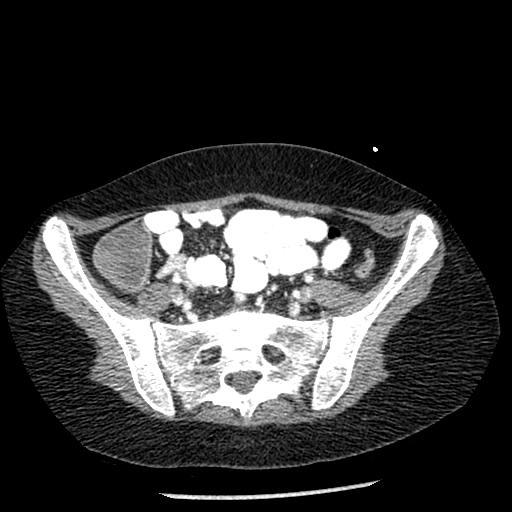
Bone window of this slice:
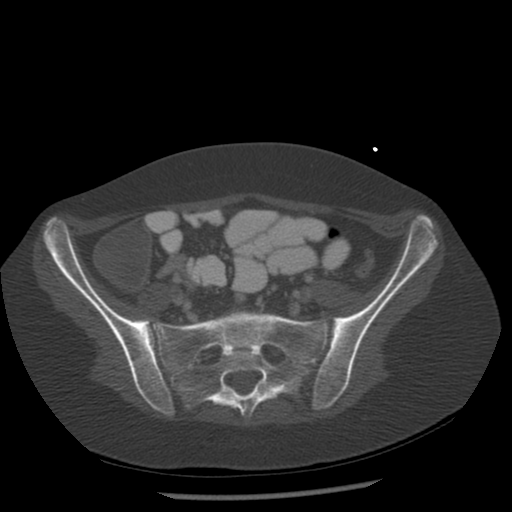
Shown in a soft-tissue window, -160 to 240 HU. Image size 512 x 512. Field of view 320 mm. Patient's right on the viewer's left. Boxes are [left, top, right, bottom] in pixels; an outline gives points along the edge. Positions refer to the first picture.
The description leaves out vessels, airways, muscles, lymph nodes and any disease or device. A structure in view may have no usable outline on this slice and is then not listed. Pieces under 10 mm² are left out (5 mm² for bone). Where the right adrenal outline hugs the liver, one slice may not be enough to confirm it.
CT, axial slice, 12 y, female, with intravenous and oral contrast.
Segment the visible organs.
- Large intestine: outline 136,218 143,220 145,228 151,235 151,263 145,287 135,293 128,293 112,285 97,271 92,260 92,253 98,240 105,233; [327, 224, 342, 240]; [354, 248, 375, 278]
- Small intestine: outline 243,208 320,218 325,221 325,240 329,243 346,237 351,244 351,253 335,269 317,267 289,274 271,274 262,290 238,304 230,291 234,262 221,230 212,224 196,229 182,217 179,222 183,236 181,250 192,258 209,253 218,255 226,267 227,284 225,287 198,286 190,295 178,271 164,279 156,277 155,273 166,261 167,254 147,228 146,212 173,210 196,213 219,209 230,218
- Bones: outline 420,214 431,220 437,245 370,324 343,392 328,407 315,409 312,405 314,383 329,349 328,344 320,358 301,377 294,393 282,392 260,402 249,416 248,410 242,415 238,408 215,404 211,400 191,403 184,399 172,385 168,370 158,354 158,338 152,328 153,348 171,397 173,413 169,415 154,409 136,389 122,347 113,332 99,312 59,270 43,238 46,223 53,217 61,220 69,232 83,272 97,294 122,316 151,319 150,327 156,322 194,325 230,314 271,315 299,321 325,320 329,340 334,317 359,311 383,289 402,256 410,226 with a hole 240,369 255,369 262,374 252,390 244,395 224,383 227,373
- Skin surface: outline 250,142 297,144 339,154 416,190 435,204 483,274 495,302 499,328 487,363 467,398 452,413 396,443 346,459 284,469 163,469 133,465 101,455 69,430 32,379 16,344 1,297 1,265 36,219 62,200 173,154 208,146